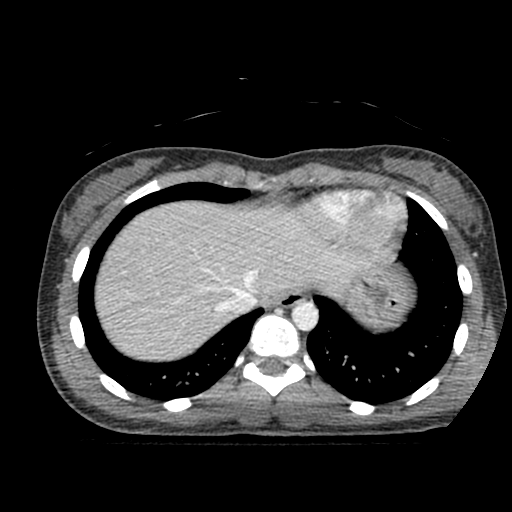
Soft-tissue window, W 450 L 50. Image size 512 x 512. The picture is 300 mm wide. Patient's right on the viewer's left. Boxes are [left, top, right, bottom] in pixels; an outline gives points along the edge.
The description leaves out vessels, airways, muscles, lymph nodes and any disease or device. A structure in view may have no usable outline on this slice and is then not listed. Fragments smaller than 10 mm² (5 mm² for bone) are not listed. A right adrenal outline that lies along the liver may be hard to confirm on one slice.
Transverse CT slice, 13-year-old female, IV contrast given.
Anatomy:
The right breast is at outline 158,155 163,157 163,165 155,174 115,196 101,209 77,239 72,242 66,240 60,228 62,216 76,193 86,182 130,162. The right lung is at outline 196,182 244,190 246,193 232,201 198,198 163,201 131,216 105,247 94,274 91,300 101,333 107,343 127,360 141,364 173,364 195,355 239,318 257,310 260,313 251,323 247,341 231,365 210,385 191,395 151,397 125,387 94,358 80,319 80,282 96,243 127,206 149,194 with a hole 179,379 186,379 190,384 176,387. The liver is at outline 180,201 212,202 237,208 251,208 270,202 280,202 291,208 298,205 299,217 312,232 332,244 365,254 377,262 354,278 342,304 324,292 297,288 281,294 269,305 261,306 254,295 242,289 213,303 211,309 214,312 238,315 189,354 167,361 136,359 120,351 102,326 95,306 98,274 111,243 133,218 157,206. Spinal canal at [262, 356, 283, 376]. The esophagus is at [279, 293, 304, 307]. The heart is at outline 362,188 385,190 402,197 405,202 407,224 397,255 390,263 322,237 300,215 304,201 317,192. Left lung at outline 411,200 436,224 453,258 461,293 459,321 445,360 416,389 386,401 354,399 321,374 308,351 308,337 322,320 324,311 315,299 329,300 361,332 374,338 390,336 410,322 420,302 420,284 401,257 408,233 408,202. The stomach is at outline 391,263 395,263 406,276 412,294 409,305 400,319 388,327 378,329 362,322 345,301 361,272. Left breast at outline 381,154 435,162 449,169 477,199 485,221 484,234 478,239 468,237 424,188 400,175 375,169 368,159. Bones at [69, 316, 84, 347]; outline 86,246 89,249 89,252 85,266 79,278 76,281 74,281 72,277 72,270 75,259 80,251; outline 102,374 111,378 119,384 124,389 129,399 120,397 107,389 100,380 100,375; outline 154,180 156,180 159,186 158,189 146,193 127,203 125,202 125,200 132,193; [164, 398, 190, 412]; outline 251,362 257,362 256,367 264,375 273,377 282,375 286,372 290,365 294,363 296,363 305,372 305,374 301,379 296,382 288,384 275,395 272,395 260,385 244,377 244,367; [251, 315, 298, 357]; [304, 355, 313, 370]; [350, 402, 373, 415]; outline 409,191 428,201 442,215 446,222 447,228 441,227 415,199 407,194 407,192; outline 434,378 437,378 438,384 431,393 414,403 407,403 417,390; [454, 324, 468, 354]; [458, 265, 472, 293]. The skin surface is at outline 376,144 416,146 448,158 475,183 493,221 505,285 505,314 491,356 477,384 445,426 411,432 360,434 260,435 228,432 222,435 190,435 161,434 155,429 148,433 133,433 125,428 105,428 94,424 79,415 58,394 40,354 36,300 52,219 64,195 81,176 110,158 141,148 197,146 268,159 309,148 347,149.